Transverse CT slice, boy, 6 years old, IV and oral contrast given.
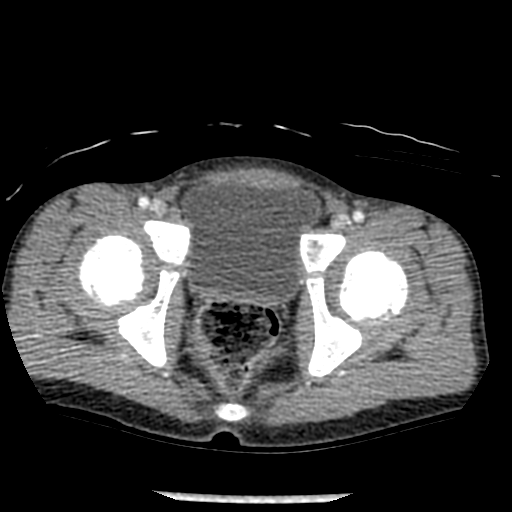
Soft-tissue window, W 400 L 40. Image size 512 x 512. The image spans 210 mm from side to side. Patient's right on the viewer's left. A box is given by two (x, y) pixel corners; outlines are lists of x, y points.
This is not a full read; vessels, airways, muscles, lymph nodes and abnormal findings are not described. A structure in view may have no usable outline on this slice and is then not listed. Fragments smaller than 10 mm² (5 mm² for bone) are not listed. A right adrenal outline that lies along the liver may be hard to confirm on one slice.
Outlined structures:
- Urinary bladder: outline (223, 180) (289, 184) (309, 190) (317, 197) (319, 216) (297, 239) (303, 279) (294, 295) (275, 300) (222, 298) (201, 295) (193, 288) (188, 269) (192, 232) (184, 214) (183, 200) (192, 188)
- Rectum: outline (224, 300) (268, 306) (281, 320) (281, 332) (273, 357) (238, 392) (222, 391) (213, 383) (193, 342) (193, 323) (198, 311) (207, 303)
- Right femoral head: outline (110, 236) (122, 236) (136, 244) (141, 254) (144, 278) (141, 291) (135, 297) (114, 305) (102, 303) (89, 295) (82, 287) (79, 278) (80, 266) (88, 250) (99, 240)
- Left femoral head: outline (365, 252) (389, 256) (399, 265) (406, 278) (407, 292) (402, 307) (392, 317) (382, 322) (361, 322) (352, 317) (340, 303) (340, 291) (346, 268) (355, 257)
- Other bones: outline (162, 270) (169, 273) (177, 272) (179, 276) (171, 291) (165, 310) (163, 339) (166, 360) (163, 365) (156, 366) (144, 358) (122, 336) (118, 330) (118, 320) (137, 307) (149, 304) (156, 297); outline (151, 220) (182, 225) (188, 229) (189, 242) (187, 251) (181, 263) (176, 264) (173, 262) (168, 262) (161, 259) (157, 254) (150, 236) (144, 229) (145, 223); (218, 404)-(245, 419); outline (303, 234) (337, 234) (344, 238) (345, 244) (340, 252) (322, 271) (316, 270) (309, 272) (306, 269) (300, 251) (300, 240); outline (318, 277) (323, 279) (324, 300) (330, 315) (341, 319) (356, 329) (362, 338) (357, 349) (330, 372) (322, 376) (312, 375) (308, 369) (314, 348) (315, 332) (313, 307) (306, 281) (309, 278)
- Skin surface: outline (224, 156) (271, 157) (299, 164) (351, 190) (427, 211) (462, 237) (479, 275) (487, 358) (475, 386) (460, 405) (435, 417) (341, 441) (301, 447) (259, 448) (223, 438) (189, 442) (161, 437) (61, 407) (43, 395) (21, 357) (1, 306) (4, 302) (1, 283) (4, 271) (1, 271) (1, 266) (26, 220) (45, 201) (75, 186) (149, 180) (194, 162)